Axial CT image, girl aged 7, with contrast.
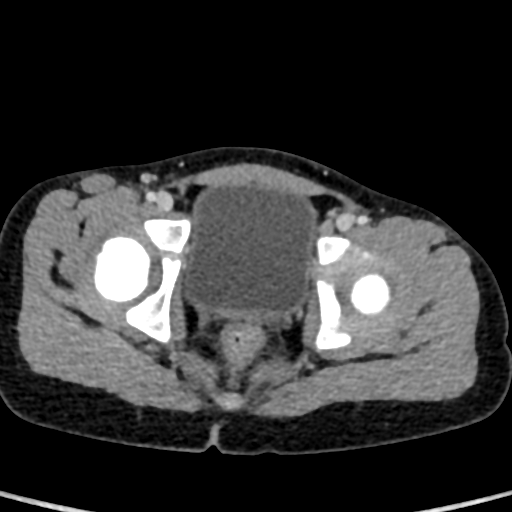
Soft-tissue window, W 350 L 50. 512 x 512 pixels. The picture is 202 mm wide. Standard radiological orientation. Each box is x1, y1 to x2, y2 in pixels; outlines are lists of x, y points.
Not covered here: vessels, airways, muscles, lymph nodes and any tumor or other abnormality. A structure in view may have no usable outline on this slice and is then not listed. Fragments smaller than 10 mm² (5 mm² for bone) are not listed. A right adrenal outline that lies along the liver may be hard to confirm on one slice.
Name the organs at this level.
Right femoral head, urinary bladder, rectum, uterus and cervix and left femoral head.
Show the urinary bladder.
Outline [232, 183, 287, 190, 306, 199, 313, 208, 315, 221, 307, 290, 301, 304, 292, 311, 262, 314, 209, 310, 192, 304, 188, 299, 186, 277, 196, 202, 205, 190].
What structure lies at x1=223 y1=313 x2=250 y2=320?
Uterus and cervix.
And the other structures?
Right femoral head: outline [118, 237, 130, 238, 136, 241, 145, 251, 149, 261, 146, 286, 135, 296, 124, 300, 105, 296, 99, 291, 95, 283, 97, 256, 107, 240]
Rectum: x1=219 y1=322 x2=265 y2=369
Left femoral head: x1=351 y1=275 x2=388 y2=313
Other bones: outline [165, 257, 172, 261, 179, 260, 180, 266, 169, 300, 169, 337, 166, 341, 161, 341, 130, 324, 126, 319, 126, 313, 160, 288, 163, 278, 162, 260]; x1=144 y1=219 x2=189 y2=252; outline [320, 280, 332, 287, 335, 299, 339, 305, 340, 311, 338, 324, 335, 330, 338, 333, 344, 333, 349, 336, 350, 340, 345, 345, 332, 348, 319, 348, 317, 346, 316, 341, 322, 324, 317, 285, 318, 281]; x1=318 y1=237 x2=349 y2=264
Skin surface: outline [220, 146, 257, 146, 303, 156, 375, 190, 416, 204, 458, 232, 487, 263, 510, 303, 506, 307, 510, 321, 511, 386, 507, 394, 510, 398, 484, 419, 460, 429, 393, 445, 321, 455, 226, 455, 128, 447, 47, 429, 1, 407, 1, 216, 33, 186, 53, 176, 100, 166, 148, 162]